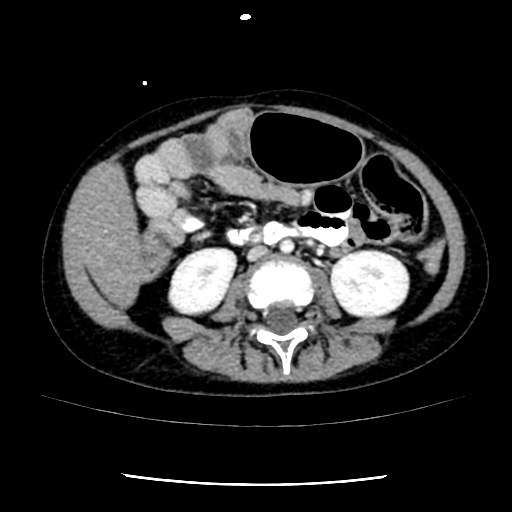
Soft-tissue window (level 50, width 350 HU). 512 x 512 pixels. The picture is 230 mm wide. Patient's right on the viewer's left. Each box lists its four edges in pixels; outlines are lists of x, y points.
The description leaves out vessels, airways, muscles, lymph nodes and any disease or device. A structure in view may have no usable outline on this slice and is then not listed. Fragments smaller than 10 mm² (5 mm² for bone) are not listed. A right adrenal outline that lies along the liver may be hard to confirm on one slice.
Transverse CT slice, female, 3 years old, IV contrast given.
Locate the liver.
Outline (115, 162) (122, 165) (126, 175) (140, 256) (137, 294) (127, 309) (110, 302) (99, 290) (86, 269) (81, 250) (81, 226) (90, 192) (100, 175); area 13.0 cm².
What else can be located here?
- Small bowel: outline (247, 106) (253, 109) (246, 134) (247, 155) (260, 175) (293, 190) (338, 184) (354, 200) (367, 205) (387, 221) (394, 240) (387, 245) (365, 244) (333, 259) (327, 254) (330, 249) (327, 244) (304, 236) (289, 236) (274, 245) (261, 243) (245, 249) (234, 247) (226, 241) (225, 229) (269, 220) (286, 224) (314, 206) (302, 208) (237, 197) (199, 174) (184, 180) (195, 190) (194, 199) (180, 198) (177, 204) (187, 207) (208, 223) (191, 233) (179, 248) (152, 227) (135, 197) (136, 161) (166, 139) (202, 133) (220, 114); area 32.7 cm²
- Large bowel: left=141, top=228, right=173, bottom=283; outline (261, 111) (298, 113) (348, 130) (363, 139) (364, 159) (377, 152) (393, 156) (399, 169) (419, 187) (425, 198) (428, 222) (424, 237) (417, 242) (404, 242) (397, 238) (392, 223) (377, 213) (366, 199) (359, 181) (359, 167) (345, 177) (307, 188) (283, 185) (262, 174) (254, 165) (248, 148) (250, 122); left=415, top=236, right=446, bottom=275; area 26.5 cm²
- Right kidney: outline (208, 247) (224, 247) (231, 250) (237, 258) (235, 270) (222, 301) (214, 310) (202, 315) (184, 315) (172, 308) (168, 301) (172, 274) (185, 257); area 7.3 cm²
- Left kidney: outline (368, 249) (379, 250) (399, 259) (407, 269) (409, 288) (405, 300) (395, 310) (371, 319) (363, 319) (349, 314) (341, 307) (332, 291) (330, 278) (332, 268) (339, 259) (351, 252); area 8.9 cm²
- Bone: left=248, top=262, right=312, bottom=307; outline (299, 327) (302, 327) (307, 332) (307, 335) (304, 339) (299, 341) (293, 348) (289, 361) (289, 372) (285, 374) (280, 355) (272, 345) (259, 341) (257, 338) (257, 333) (259, 330) (262, 329) (277, 335) (285, 335)
- Body surface (skin): outline (277, 90) (326, 94) (364, 110) (415, 144) (452, 180) (477, 219) (487, 251) (487, 288) (481, 307) (468, 329) (445, 352) (413, 371) (356, 389) (319, 394) (226, 397) (175, 393) (112, 377) (81, 361) (54, 330) (42, 294) (42, 256) (48, 225) (72, 175) (112, 134) (157, 107) (187, 98)